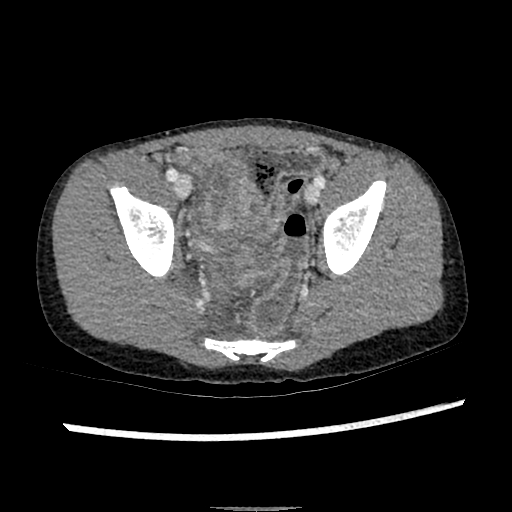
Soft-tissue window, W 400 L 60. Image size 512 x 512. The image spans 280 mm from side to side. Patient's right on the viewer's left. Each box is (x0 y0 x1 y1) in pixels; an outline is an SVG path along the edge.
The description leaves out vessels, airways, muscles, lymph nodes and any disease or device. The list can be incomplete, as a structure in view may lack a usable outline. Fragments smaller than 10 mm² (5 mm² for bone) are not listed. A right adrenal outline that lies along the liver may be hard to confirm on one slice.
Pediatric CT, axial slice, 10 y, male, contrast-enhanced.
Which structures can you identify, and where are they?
[{"structure": "small intestine", "location": ["outline M306 145L325 148L327 167L313 176L300 174L286 179L274 197L267 226L241 248L232 261L221 263L194 252L191 219L195 178L175 166L174 153L195 147L283 149Z"]},
{"structure": "large intestine", "location": ["outline M297 176H305L307 181L301 191L297 205L284 216L281 222L277 237L274 270L267 279L258 285L243 288L239 284L234 271L236 258L243 249L267 230L281 187L289 179Z"]},
{"structure": "rectum", "location": ["outline M293 212L303 214L307 220L308 255L303 266L296 300L283 330L276 335L263 337L250 328L246 315L251 305L271 288L282 225L287 216Z"]},
{"structure": "bones", "location": ["outline M122 186L134 197L163 208L172 220L174 227L172 259L170 267L162 276H154L146 271L128 247L110 191L113 187Z", "outline M207 338L228 342L238 340H259L269 343H281L293 340L295 346L290 349L281 351L271 359L264 362L261 359L267 353L266 352L255 354L234 352L233 353L238 357V359L233 360L220 351L208 349L204 344Z", "outline M378 180L385 182L386 189L371 237L355 264L343 274H336L328 267L325 256L323 244L325 221L334 210L364 194Z"]},
{"structure": "skin surface", "location": ["outline M240 118L293 120L380 142L405 153L429 175L453 218L465 269L467 311L455 337L430 351L356 375L309 382L214 385L122 373L75 351L54 334L38 295L36 248L44 206L62 173L84 154L107 144L201 122Z"]}]